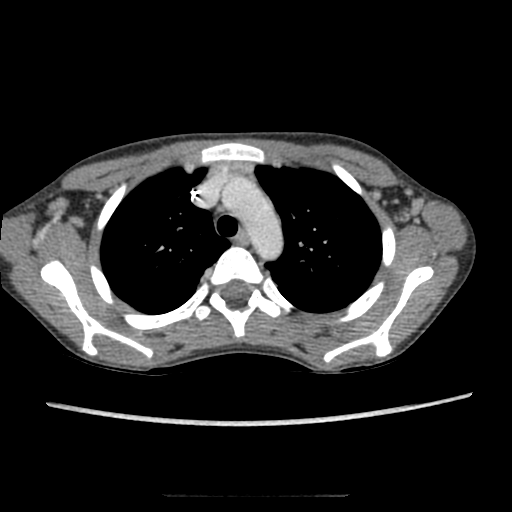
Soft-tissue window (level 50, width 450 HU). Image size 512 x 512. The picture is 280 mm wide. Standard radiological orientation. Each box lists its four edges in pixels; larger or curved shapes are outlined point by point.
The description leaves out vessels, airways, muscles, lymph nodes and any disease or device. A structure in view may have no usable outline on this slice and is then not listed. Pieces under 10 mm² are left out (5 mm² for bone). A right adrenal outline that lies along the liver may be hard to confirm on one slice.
CT, axial slice, 8-year-old boy, IV and oral contrast given.
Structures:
Right lung: outline (173, 168) (180, 168) (189, 175) (199, 169) (204, 170) (201, 179) (189, 190) (189, 201) (209, 213) (215, 233) (229, 245) (203, 270) (195, 290) (180, 305) (163, 313) (147, 313) (114, 292) (102, 267) (100, 249) (106, 226) (124, 199) (142, 183)
Vertebral canal: left=222, top=279, right=249, bottom=305
Esophagus: left=232, top=227, right=249, bottom=246
Left lung: outline (258, 166) (316, 170) (334, 176) (358, 195) (373, 215) (381, 235) (381, 258) (364, 291) (345, 306) (332, 311) (306, 311) (280, 292) (266, 265) (282, 255) (286, 240) (280, 214) (256, 176)
Bone: outline (52, 261) (59, 262) (72, 277) (82, 307) (90, 317) (105, 329) (149, 348) (152, 352) (151, 356) (148, 357) (135, 347) (101, 332) (94, 332) (90, 340) (96, 353) (92, 355) (86, 352) (83, 349) (85, 335) (82, 323) (71, 310) (61, 292) (55, 286) (44, 281) (41, 276) (41, 269); outline (92, 267) (96, 268) (101, 272) (105, 278) (111, 299) (109, 303) (101, 297) (96, 289) (91, 275); outline (121, 187) (124, 188) (124, 193) (120, 201) (106, 222) (99, 228) (98, 220) (106, 202); outline (204, 284) (206, 284) (207, 286) (207, 292) (197, 306) (205, 306) (208, 308) (209, 313) (202, 319) (197, 317) (194, 310) (188, 317) (172, 322) (165, 326) (150, 329) (139, 329) (131, 325) (126, 318) (130, 314) (153, 316) (171, 312) (189, 300); left=202, top=143, right=263, bottom=162; outline (267, 278) (270, 279) (278, 292) (290, 304) (289, 307) (286, 310) (281, 306) (279, 308) (279, 314) (273, 317) (262, 311) (260, 307) (256, 305) (245, 321) (244, 334) (236, 336) (229, 320) (211, 304) (210, 298) (212, 294) (216, 293) (224, 301) (225, 306) (230, 311) (237, 310) (241, 313) (250, 309) (251, 307) (248, 304) (248, 300) (254, 290) (258, 290) (260, 294) (267, 300) (270, 299) (263, 288) (264, 282); left=211, top=247, right=262, bottom=284; outline (425, 266) (430, 267) (433, 273) (429, 279) (414, 288) (405, 305) (394, 318) (388, 330) (387, 339) (391, 349) (387, 354) (379, 356) (376, 353) (377, 347) (371, 341) (344, 350) (335, 355) (329, 361) (324, 359) (324, 356) (329, 351) (353, 341) (365, 338) (376, 331) (396, 307) (405, 279) (409, 273) (416, 268); left=334, top=166, right=361, bottom=192; outline (379, 283) (382, 285) (380, 294) (369, 308) (358, 317) (349, 320) (344, 320) (343, 318) (350, 313) (350, 308) (354, 302) (368, 290); left=382, top=229, right=395, bottom=264
Body surface (skin): outline (272, 131) (322, 132) (363, 142) (452, 202) (468, 220) (474, 235) (475, 253) (467, 277) (427, 329) (389, 363) (319, 373) (277, 357) (237, 353) (141, 373) (115, 371) (91, 365) (74, 356) (1, 288) (1, 217) (77, 162) (116, 146) (160, 136)